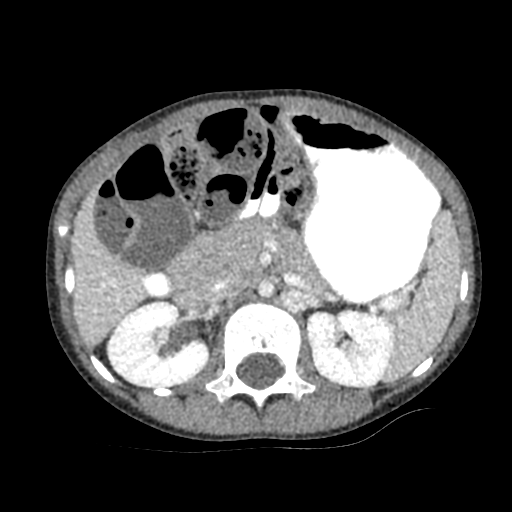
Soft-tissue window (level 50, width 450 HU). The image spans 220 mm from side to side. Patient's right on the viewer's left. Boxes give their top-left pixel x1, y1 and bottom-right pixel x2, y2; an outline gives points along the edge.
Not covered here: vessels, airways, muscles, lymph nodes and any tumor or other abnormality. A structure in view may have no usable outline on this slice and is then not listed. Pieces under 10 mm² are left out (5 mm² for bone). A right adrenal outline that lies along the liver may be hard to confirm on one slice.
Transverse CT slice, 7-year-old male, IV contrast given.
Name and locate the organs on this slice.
The vertebral canal is at outline [252, 356, 261, 356, 273, 361, 277, 365, 277, 372, 275, 376, 269, 381, 262, 384, 254, 383, 246, 379, 244, 376, 244, 366, 247, 360]. Liver at outline [94, 187, 97, 189, 93, 199, 92, 219, 96, 241, 113, 263, 137, 278, 143, 298, 124, 313, 98, 343, 91, 346, 82, 336, 74, 317, 75, 277, 71, 235, 75, 217]. Spleen: outline [444, 210, 453, 219, 460, 258, 459, 286, 451, 319, 440, 341, 423, 359, 400, 378, 386, 383, 384, 380, 395, 348, 394, 326, 422, 284, 433, 226]. Stomach: outline [289, 109, 351, 122, 384, 135, 437, 189, 441, 204, 431, 226, 423, 261, 414, 277, 404, 286, 367, 303, 353, 303, 340, 297, 311, 261, 302, 241, 302, 229, 314, 204, 315, 187, 302, 148, 282, 122, 283, 114]. The pancreas is at outline [266, 222, 292, 230, 299, 237, 305, 255, 323, 281, 318, 288, 306, 284, 283, 267, 280, 244, 272, 237, 265, 237, 261, 241, 258, 264, 253, 273, 245, 275, 226, 268, 196, 285, 174, 286, 168, 267, 199, 232, 215, 232, 243, 223]; x1=384 y1=302 x2=406 y2=320. Duodenum: outline [225, 271, 234, 272, 237, 276, 237, 281, 235, 285, 221, 298, 190, 308, 182, 308, 175, 302, 174, 295, 176, 290, 195, 288, 206, 282, 216, 274]. The small bowel is at outline [162, 272, 165, 273, 169, 279, 172, 291, 171, 294, 166, 298, 150, 297, 146, 299, 140, 281, 140, 275, 150, 275]; outline [265, 122, 274, 136, 277, 149, 275, 173, 279, 219, 238, 222, 237, 219, 248, 202, 256, 176, 266, 156, 269, 133]. Large bowel: outline [231, 107, 251, 108, 266, 130, 263, 157, 241, 211, 221, 227, 202, 228, 196, 232, 163, 270, 133, 271, 116, 263, 101, 246, 96, 232, 95, 203, 105, 178, 141, 145, 201, 116]; outline [264, 103, 274, 104, 280, 108, 278, 114, 279, 124, 299, 150, 309, 174, 311, 196, 303, 213, 295, 221, 285, 221, 281, 217, 278, 183, 280, 152, 275, 133, 260, 112, 260, 105]. Right kidney at outline [153, 301, 169, 302, 179, 313, 174, 322, 155, 336, 154, 351, 158, 356, 171, 357, 195, 339, 203, 340, 208, 346, 205, 363, 196, 375, 166, 387, 143, 387, 125, 380, 113, 369, 107, 355, 108, 339, 121, 319, 133, 309]. Left kidney: outline [344, 309, 372, 312, 385, 319, 391, 327, 392, 354, 380, 380, 371, 387, 357, 388, 334, 383, 317, 371, 312, 360, 306, 331, 308, 316, 315, 311, 335, 314]. Bone at x1=60 y1=227 x2=66 y2=233; x1=65 y1=268 x2=74 y2=292; x1=91 y1=356 x2=114 y2=382; x1=154 y1=388 x2=171 y2=396; outline [250, 304, 272, 306, 293, 318, 300, 336, 295, 370, 301, 379, 315, 387, 311, 392, 303, 393, 299, 398, 291, 392, 271, 393, 258, 405, 251, 395, 244, 392, 220, 401, 214, 392, 206, 388, 206, 384, 217, 379, 225, 367, 223, 350, 226, 324, 237, 310] with a hole [256, 351, 275, 353, 285, 366, 285, 373, 262, 390, 246, 385, 235, 373, 242, 358]; x1=413 y1=357 x2=432 y2=376; x1=460 y1=271 x2=468 y2=300. The body surface (skin) is at outline [283, 89, 320, 92, 370, 110, 415, 137, 450, 169, 468, 198, 479, 239, 481, 289, 475, 322, 456, 357, 423, 391, 395, 411, 347, 433, 308, 441, 232, 442, 200, 441, 166, 433, 124, 413, 97, 393, 72, 364, 56, 336, 46, 291, 47, 234, 54, 203, 70, 175, 89, 155, 154, 111, 198, 95].